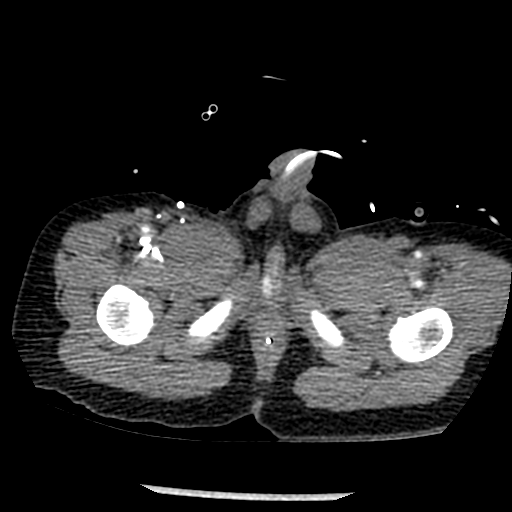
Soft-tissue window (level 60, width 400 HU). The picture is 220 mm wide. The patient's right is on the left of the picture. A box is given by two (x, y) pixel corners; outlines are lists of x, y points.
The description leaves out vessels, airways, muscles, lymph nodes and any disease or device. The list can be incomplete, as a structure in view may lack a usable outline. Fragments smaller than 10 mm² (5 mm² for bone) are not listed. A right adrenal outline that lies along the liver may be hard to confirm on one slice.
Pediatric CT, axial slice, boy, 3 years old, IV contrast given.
Structures:
Gonads (testes): (247, 195)-(272, 228); (289, 203)-(321, 233)
Right proximal femur: (97, 285)-(152, 344)
Left proximal femur: outline (431, 308) (442, 310) (448, 316) (451, 323) (451, 336) (448, 342) (438, 352) (426, 359) (420, 361) (404, 360) (392, 349) (389, 337) (390, 330) (396, 324) (399, 317) (406, 318)
Other bones: outline (227, 299) (231, 302) (228, 314) (214, 331) (212, 331) (203, 338) (196, 335) (190, 335) (189, 330) (195, 321) (218, 303); outline (313, 310) (316, 310) (323, 314) (339, 331) (343, 339) (340, 345) (331, 345) (318, 334) (311, 318) (311, 312)
Outer skin contour: outline (291, 151) (303, 151) (311, 157) (315, 191) (347, 223) (425, 214) (478, 224) (510, 235) (511, 278) (507, 300) (510, 305) (479, 379) (458, 411) (442, 428) (420, 437) (327, 443) (287, 441) (249, 421) (212, 428) (176, 429) (97, 415) (46, 389) (32, 377) (14, 336) (14, 309) (36, 239) (57, 213) (87, 198) (128, 192) (155, 192) (201, 206) (222, 206) (252, 186) (277, 158)